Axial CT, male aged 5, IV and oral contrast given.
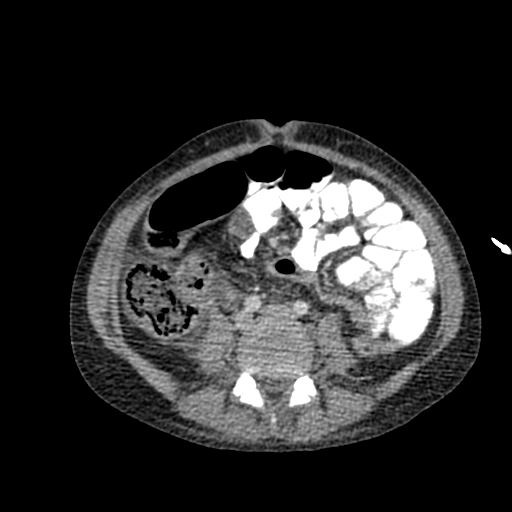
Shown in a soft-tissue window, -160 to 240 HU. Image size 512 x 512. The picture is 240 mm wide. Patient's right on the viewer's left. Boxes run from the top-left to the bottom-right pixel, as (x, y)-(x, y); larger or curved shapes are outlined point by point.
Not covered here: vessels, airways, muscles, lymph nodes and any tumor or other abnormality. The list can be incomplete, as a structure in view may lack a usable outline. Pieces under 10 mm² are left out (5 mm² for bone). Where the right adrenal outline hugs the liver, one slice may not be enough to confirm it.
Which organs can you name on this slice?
Large bowel and small bowel.
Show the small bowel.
Outline (332, 173) (344, 182) (359, 177) (377, 186) (425, 234) (425, 246) (436, 277) (437, 297) (433, 301) (431, 317) (415, 345) (403, 349) (389, 335) (377, 334) (373, 330) (366, 300) (338, 282) (336, 267) (343, 259) (342, 255) (324, 257) (318, 269) (306, 267) (294, 258) (292, 251) (301, 237) (301, 229) (291, 215) (273, 227) (257, 247) (253, 259) (248, 260) (241, 255) (226, 259) (204, 296) (183, 290) (175, 262) (169, 257) (153, 254) (144, 245) (143, 227) (155, 234) (184, 235) (192, 234) (202, 225) (229, 217) (246, 197) (251, 182) (273, 183) (282, 191) (306, 190).
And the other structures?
- Large bowel: outline (144, 259) (162, 260) (171, 264) (181, 293) (194, 299) (200, 306) (201, 320) (188, 337) (178, 341) (154, 339) (124, 314) (120, 302) (122, 273) (133, 262); outline (261, 145) (306, 150) (326, 158) (333, 168) (319, 180) (294, 189) (280, 188) (274, 180) (250, 179) (236, 207) (220, 217) (203, 221) (188, 232) (164, 233) (148, 224) (152, 203) (167, 187); outline (284, 255) (289, 256) (298, 266) (306, 270) (313, 270) (323, 290) (343, 294) (358, 300) (365, 308) (370, 332) (374, 336) (387, 338) (394, 344) (395, 348) (388, 353) (368, 358) (355, 354) (351, 348) (350, 339) (353, 324) (347, 312) (328, 305) (303, 283) (277, 277) (268, 270) (268, 263) (272, 259)
- Bone: outline (250, 369) (251, 371) (249, 375) (255, 382) (256, 389) (259, 392) (262, 399) (262, 404) (259, 407) (241, 401) (240, 396) (236, 395) (233, 392) (233, 389) (240, 376) (244, 372) (249, 371); outline (305, 375) (312, 381) (316, 392) (315, 394) (312, 396) (311, 395) (309, 397) (309, 401) (305, 403) (290, 405) (290, 398) (294, 390) (294, 383) (298, 378)
- Body surface (skin): outline (247, 119) (320, 122) (344, 128) (367, 139) (419, 179) (441, 206) (461, 241) (479, 300) (481, 332) (476, 357) (454, 389) (392, 431) (357, 443) (311, 451) (243, 452) (206, 447) (160, 431) (116, 409) (94, 392) (77, 366) (70, 340) (70, 295) (80, 256) (102, 215) (133, 181) (190, 139) (216, 126)